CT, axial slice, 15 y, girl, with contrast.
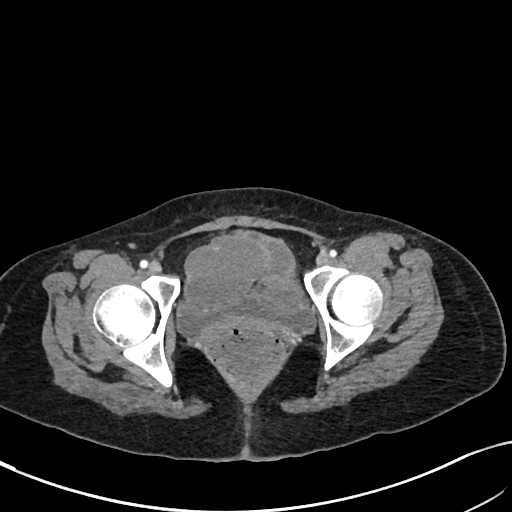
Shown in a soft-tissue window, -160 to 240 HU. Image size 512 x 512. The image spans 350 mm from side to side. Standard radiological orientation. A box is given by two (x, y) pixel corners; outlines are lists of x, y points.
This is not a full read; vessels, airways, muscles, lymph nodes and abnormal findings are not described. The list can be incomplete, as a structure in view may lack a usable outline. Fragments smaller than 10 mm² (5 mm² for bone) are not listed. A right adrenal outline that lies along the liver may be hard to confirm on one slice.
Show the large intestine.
Outline (223, 234) (257, 239) (272, 271) (297, 271) (309, 309) (296, 304) (269, 305) (253, 297) (213, 307) (203, 307) (185, 300) (186, 258) (195, 249); 30.1 cm².
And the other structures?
- Right femoral head: outline (124, 284) (134, 286) (144, 293) (154, 309) (153, 325) (148, 334) (137, 343) (129, 346) (122, 346) (110, 340) (96, 327) (93, 320) (94, 306) (98, 298) (109, 288); 13.7 cm²
- Urinary bladder: outline (249, 298) (267, 306) (303, 308) (314, 315) (315, 327) (308, 334) (300, 334) (255, 319) (234, 318) (218, 323) (194, 337) (183, 335) (177, 328) (176, 313) (178, 306) (183, 302) (196, 308) (212, 309); outline (240, 229) (259, 232) (284, 243) (288, 247) (293, 256) (294, 266) (290, 269) (274, 270) (271, 268) (268, 264) (266, 248) (263, 243) (256, 237) (237, 235) (235, 232); 19.0 cm²
- Rectum: outline (234, 326) (263, 328) (277, 335) (285, 345) (286, 356) (279, 368) (264, 385) (251, 393) (242, 392) (203, 350) (212, 336) (225, 328); 18.0 cm²
- Left femoral head: outline (356, 274) (365, 276) (374, 281) (379, 286) (383, 297) (383, 304) (378, 315) (372, 321) (363, 325) (351, 325) (346, 323) (336, 315) (332, 307) (332, 297) (338, 284) (345, 277); 9.7 cm²
- Other bones: outline (153, 275) (179, 281) (179, 293) (172, 302) (163, 334) (163, 351) (172, 379) (169, 386) (165, 386) (142, 367) (130, 361) (124, 355) (122, 349) (137, 344) (150, 333) (154, 334) (158, 328) (161, 319) (158, 302) (141, 286) (143, 281); outline (326, 265) (344, 268) (348, 271) (333, 283) (325, 297) (328, 315) (333, 320) (342, 321) (351, 326) (363, 326) (369, 323) (373, 326) (370, 334) (361, 344) (328, 369) (325, 368) (326, 327) (304, 282) (306, 274)
- Skin surface: outline (251, 187) (286, 190) (345, 210) (384, 216) (434, 236) (461, 253) (487, 284) (501, 315) (507, 355) (494, 385) (450, 411) (414, 427) (380, 433) (335, 449) (273, 461) (195, 461) (154, 454) (138, 455) (75, 437) (0, 408) (2, 272) (39, 250) (101, 230) (179, 196)